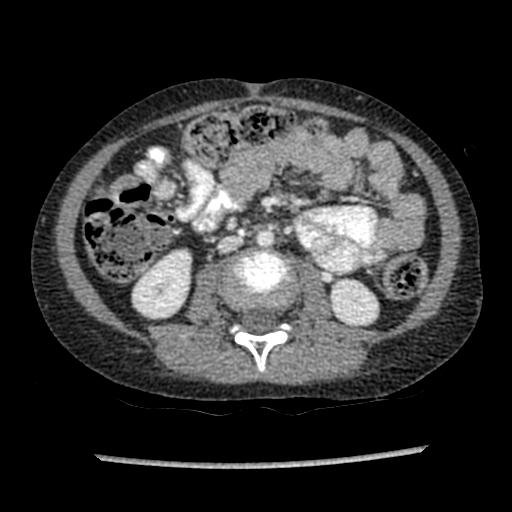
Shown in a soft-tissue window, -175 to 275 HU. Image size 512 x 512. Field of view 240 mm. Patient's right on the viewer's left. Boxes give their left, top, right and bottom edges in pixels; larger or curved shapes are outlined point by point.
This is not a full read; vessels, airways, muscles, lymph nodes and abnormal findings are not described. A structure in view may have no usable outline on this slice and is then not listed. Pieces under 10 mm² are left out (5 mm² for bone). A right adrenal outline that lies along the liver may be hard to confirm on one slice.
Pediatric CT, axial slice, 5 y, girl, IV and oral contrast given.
Outlined structures:
[{"structure": "small intestine", "location": ["outline (313, 124) (323, 125) (337, 134) (358, 128) (368, 137) (385, 140) (394, 146) (400, 160) (401, 185) (424, 203) (423, 232) (418, 242) (375, 265) (353, 270) (326, 269) (307, 257) (296, 229) (298, 214) (316, 197) (316, 183) (308, 174) (298, 170) (276, 171) (266, 178) (249, 200) (216, 225) (191, 230) (156, 184) (137, 166) (148, 149) (158, 147) (211, 172) (222, 172) (257, 152) (273, 148) (296, 130)"]},
{"structure": "large intestine", "location": ["outline (129, 178) (142, 178) (154, 186) (163, 206) (177, 218) (178, 236) (165, 252) (131, 280) (124, 281) (109, 277) (96, 265) (82, 238) (80, 211) (89, 194)", "outline (252, 105) (287, 108) (300, 117) (318, 113) (325, 125) (318, 132) (310, 132) (303, 126) (296, 127) (281, 140) (218, 166) (199, 163) (183, 150) (178, 134) (198, 116) (214, 110) (235, 110)", "left=382, top=253, right=429, bottom=298"]},
{"structure": "right kidney", "location": ["outline (177, 248) (185, 249) (191, 259) (187, 296) (183, 303) (170, 315) (161, 318) (145, 317) (134, 307) (132, 301) (134, 286) (152, 265)"]},
{"structure": "left kidney", "location": ["left=330, top=277, right=379, bottom=326"]},
{"structure": "skeleton", "location": ["outline (234, 326) (236, 334) (241, 331) (252, 335) (262, 336) (272, 332) (283, 331) (286, 333) (287, 337) (283, 343) (273, 345) (267, 352) (265, 357) (264, 368) (261, 371) (258, 368) (257, 362) (252, 352) (245, 345) (239, 344) (234, 339) (236, 335) (229, 330)", "left=239, top=251, right=286, bottom=290"]},
{"structure": "outer skin contour", "location": ["outline (208, 78) (252, 82) (312, 78) (343, 84) (365, 92) (403, 114) (446, 154) (461, 176) (475, 209) (482, 295) (473, 329) (461, 347) (442, 365) (416, 383) (376, 400) (192, 402) (167, 399) (117, 384) (83, 364) (59, 342) (39, 308) (31, 275) (34, 228) (52, 184) (78, 149) (117, 114) (169, 86)"]}]